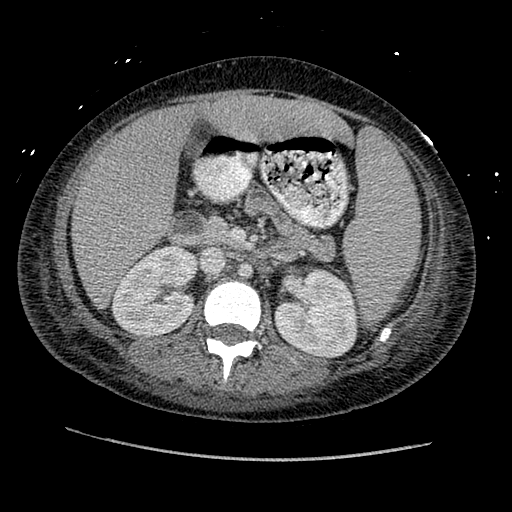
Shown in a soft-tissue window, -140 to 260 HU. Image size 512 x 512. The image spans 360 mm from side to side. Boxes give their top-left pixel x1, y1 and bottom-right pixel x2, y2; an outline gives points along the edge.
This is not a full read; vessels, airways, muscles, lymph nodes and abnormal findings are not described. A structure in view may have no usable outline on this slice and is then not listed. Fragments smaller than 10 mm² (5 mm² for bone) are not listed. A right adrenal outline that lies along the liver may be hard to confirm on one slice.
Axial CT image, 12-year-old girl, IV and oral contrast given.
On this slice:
| Organ or tissue | Where |
|---|---|
| Liver | outline [232, 95, 291, 98, 327, 106, 351, 128, 355, 147, 352, 149, 329, 137, 312, 134, 274, 141, 251, 141, 216, 131, 210, 120, 196, 117, 181, 149, 172, 220, 166, 237, 126, 270, 113, 289, 109, 308, 102, 311, 86, 293, 76, 272, 72, 253, 70, 213, 84, 171, 116, 134, 143, 114, 162, 106] |
| Right kidney | outline [164, 246, 178, 246, 195, 256, 198, 274, 188, 290, 194, 300, 191, 313, 181, 325, 167, 333, 142, 335, 127, 331, 114, 316, 112, 301, 115, 291, 137, 262] |
| Duodenum | x1=168 y1=211 x2=204 y2=249; x1=258 y1=241 x2=296 y2=261 |
| Gallbladder | outline [200, 118, 205, 119, 210, 123, 213, 128, 213, 132, 203, 143, 195, 159, 191, 161, 183, 155, 183, 150, 192, 125, 196, 120] |
| Stomach | outline [217, 135, 251, 143, 274, 143, 299, 136, 327, 138, 339, 150, 347, 168, 349, 198, 343, 216, 324, 230, 307, 227, 289, 215, 259, 182, 253, 183, 234, 200, 222, 202, 204, 196, 193, 180, 194, 164, 205, 143] |
| Pancreas | x1=206 y1=216 x2=228 y2=242 |
| Vertebral canal | x1=213 y1=324 x2=247 y2=343 |
| Small bowel | outline [256, 184, 262, 186, 282, 211, 296, 224, 317, 234, 329, 233, 335, 243, 334, 258, 329, 262, 320, 261, 308, 250, 283, 236, 269, 215, 264, 213, 248, 215, 244, 210, 246, 195] |
| Left kidney | outline [298, 267, 326, 270, 348, 288, 356, 311, 357, 333, 352, 345, 343, 354, 331, 357, 311, 355, 292, 346, 279, 333, 274, 313, 280, 304, 292, 298, 289, 273] |
| Spleen | outline [366, 126, 377, 129, 404, 159, 415, 184, 421, 212, 418, 256, 393, 306, 374, 330, 367, 327, 362, 319, 350, 271, 341, 252, 341, 241, 354, 216, 357, 201, 357, 136, 359, 130] |
| Bone | x1=204 y1=282 x2=260 y2=331; outline [208, 338, 220, 341, 226, 349, 230, 349, 237, 343, 241, 343, 244, 341, 250, 340, 256, 343, 248, 356, 237, 355, 232, 360, 229, 373, 227, 377, 224, 379, 223, 360, 218, 354, 212, 353, 208, 350, 206, 341]; x1=380 y1=328 x2=390 y2=341 |
| Body surface (skin) | outline [242, 56, 279, 56, 309, 62, 335, 72, 384, 99, 430, 140, 467, 210, 475, 248, 475, 287, 465, 324, 453, 345, 431, 370, 399, 393, 370, 407, 289, 423, 236, 423, 158, 411, 115, 395, 59, 362, 41, 343, 24, 312, 17, 275, 20, 236, 34, 194, 65, 145, 91, 119, 137, 88, 195, 66] |